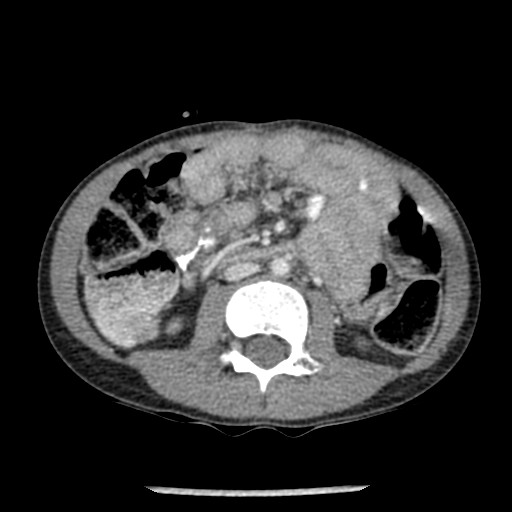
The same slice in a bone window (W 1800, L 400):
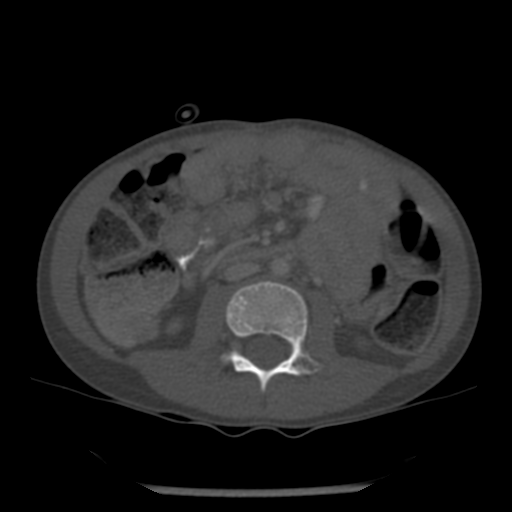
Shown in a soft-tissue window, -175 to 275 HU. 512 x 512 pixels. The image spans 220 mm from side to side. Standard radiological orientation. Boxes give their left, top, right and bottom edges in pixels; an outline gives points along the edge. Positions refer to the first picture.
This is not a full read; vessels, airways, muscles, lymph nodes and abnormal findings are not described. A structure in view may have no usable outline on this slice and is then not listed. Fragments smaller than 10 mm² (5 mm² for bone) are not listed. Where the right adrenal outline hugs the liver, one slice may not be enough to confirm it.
Pediatric CT, axial slice, 5 y, boy, with intravenous and oral contrast.
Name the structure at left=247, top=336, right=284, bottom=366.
Spinal canal.
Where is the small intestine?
Outline (284, 133) (294, 135) (308, 146) (329, 141) (361, 152) (384, 166) (399, 181) (395, 211) (384, 224) (379, 257) (367, 266) (367, 286) (363, 296) (351, 303) (338, 305) (322, 277) (303, 266) (297, 237) (311, 223) (307, 199) (316, 190) (294, 182) (285, 169) (267, 160) (245, 162) (226, 176) (226, 195) (237, 202) (253, 203) (256, 216) (246, 226) (222, 238) (201, 261) (194, 261) (196, 281) (193, 291) (188, 291) (184, 287) (183, 269) (165, 244) (168, 223) (197, 208) (182, 185) (188, 162) (205, 153) (213, 144) (233, 136) (258, 135) (269, 140).
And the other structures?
- Duodenum: outline (286, 242) (290, 242) (296, 246) (297, 250) (295, 253) (289, 254) (282, 252) (267, 258) (236, 260) (224, 265) (220, 273) (217, 271) (220, 262) (226, 257) (235, 254) (270, 248)
- Large intestine: outline (188, 147) (206, 147) (185, 162) (177, 183) (193, 207) (172, 216) (161, 237) (163, 247) (178, 266) (181, 276) (179, 290) (162, 309) (153, 338) (131, 347) (117, 347) (100, 333) (84, 305) (85, 284) (80, 264) (88, 223) (127, 167) (155, 154); outline (401, 180) (435, 227) (444, 262) (442, 304) (437, 324) (426, 348) (415, 355) (388, 350) (374, 337) (368, 320) (349, 321) (343, 314) (345, 308) (364, 300) (368, 294) (369, 270) (381, 259) (387, 225) (398, 212)
- Right kidney: left=165, top=316, right=184, bottom=336
- Left kidney: left=354, top=335, right=373, bottom=353
- Bones: outline (260, 281) (280, 283) (302, 297) (307, 310) (307, 329) (302, 348) (318, 364) (316, 374) (311, 376) (304, 373) (276, 374) (270, 378) (264, 391) (260, 389) (255, 374) (238, 372) (231, 362) (223, 364) (221, 357) (235, 349) (265, 370) (289, 357) (291, 345) (283, 337) (262, 332) (237, 336) (226, 321) (226, 307) (233, 294) (244, 286)
- Skin surface: outline (284, 119) (322, 122) (364, 136) (417, 165) (449, 197) (471, 237) (480, 276) (477, 320) (460, 358) (436, 384) (396, 409) (364, 419) (312, 428) (207, 425) (175, 415) (135, 409) (90, 386) (69, 368) (55, 350) (44, 328) (38, 304) (40, 255) (48, 229) (63, 202) (100, 165) (149, 138) (183, 124) (193, 121)